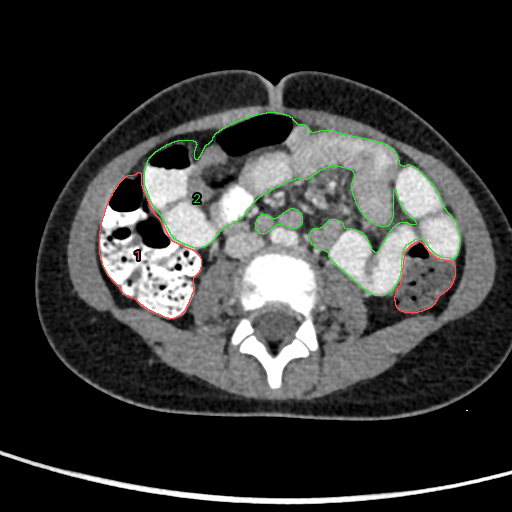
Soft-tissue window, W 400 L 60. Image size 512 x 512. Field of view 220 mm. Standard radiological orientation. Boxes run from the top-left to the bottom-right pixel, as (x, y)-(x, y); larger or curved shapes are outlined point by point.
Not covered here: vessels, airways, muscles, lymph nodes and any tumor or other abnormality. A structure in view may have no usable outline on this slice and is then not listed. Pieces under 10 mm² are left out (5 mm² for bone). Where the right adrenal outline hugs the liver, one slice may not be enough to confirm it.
Axial CT image, 6 y, girl, with contrast.
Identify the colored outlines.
1: large intestine
2: small intestine
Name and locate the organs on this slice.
Large intestine: outline (137, 172) (141, 173) (147, 199) (170, 238) (194, 250) (201, 258) (189, 302) (185, 310) (174, 318) (155, 313) (123, 294) (107, 275) (100, 259) (99, 231) (108, 200) (125, 176); outline (417, 241) (422, 242) (437, 258) (452, 261) (455, 265) (455, 276) (451, 286) (438, 297) (431, 307) (418, 312) (404, 312) (396, 307) (394, 296) (402, 277) (404, 253) (411, 244)
Small intestine: outline (266, 112) (289, 115) (312, 132) (331, 130) (382, 142) (393, 148) (401, 165) (417, 168) (439, 193) (459, 230) (457, 255) (454, 258) (441, 257) (422, 239) (415, 239) (403, 250) (400, 276) (390, 292) (374, 295) (362, 288) (330, 259) (326, 251) (311, 244) (310, 231) (329, 219) (336, 219) (345, 228) (362, 232) (376, 252) (397, 223) (416, 223) (402, 209) (395, 190) (390, 224) (379, 226) (368, 220) (352, 194) (353, 172) (340, 166) (326, 167) (307, 179) (293, 179) (263, 194) (240, 219) (223, 228) (205, 246) (192, 247) (173, 238) (144, 186) (148, 158) (166, 144) (193, 140) (197, 144) (194, 151) (197, 159) (216, 132) (242, 118); outline (290, 208) (297, 209) (301, 213) (302, 222) (298, 227) (292, 228) (278, 224) (263, 234) (259, 233) (255, 229) (256, 219) (261, 214) (267, 214) (272, 218) (275, 218)
Skeleton: outline (267, 254) (282, 254) (302, 260) (311, 270) (314, 281) (313, 303) (308, 317) (315, 334) (316, 346) (303, 357) (291, 359) (283, 367) (277, 387) (270, 385) (261, 362) (255, 356) (243, 352) (233, 341) (237, 327) (245, 320) (254, 337) (275, 357) (294, 340) (306, 320) (305, 315) (282, 301) (268, 301) (252, 309) (244, 306) (243, 296) (254, 288) (245, 280) (246, 270) (254, 259)
Outer skin contour: outline (227, 69) (246, 70) (267, 77) (319, 71) (371, 86) (424, 119) (473, 168) (510, 215) (511, 224) (510, 359) (483, 384) (443, 409) (402, 420) (188, 415) (120, 401) (81, 379) (57, 356) (44, 334) (36, 308) (35, 267) (44, 227) (64, 185) (102, 137) (151, 96) (186, 78)